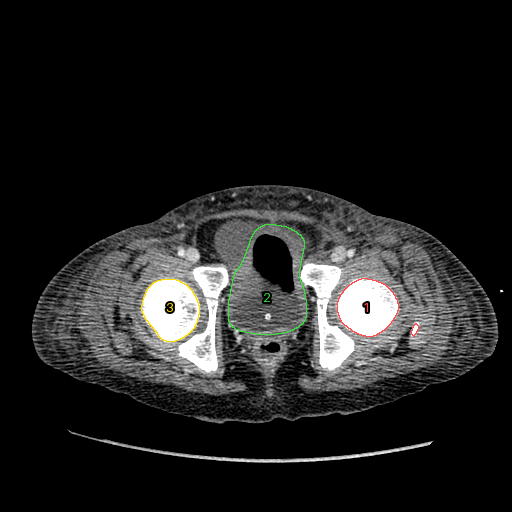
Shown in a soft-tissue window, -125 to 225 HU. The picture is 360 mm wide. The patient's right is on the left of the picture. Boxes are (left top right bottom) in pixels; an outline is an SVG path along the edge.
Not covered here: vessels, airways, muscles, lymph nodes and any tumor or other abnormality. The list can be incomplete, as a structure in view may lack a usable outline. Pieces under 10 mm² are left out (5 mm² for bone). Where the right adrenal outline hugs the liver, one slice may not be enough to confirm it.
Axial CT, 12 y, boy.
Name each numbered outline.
1: left proximal femur
2: urinary bladder
3: right femoral head
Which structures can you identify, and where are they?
- Right femoral head: outline M161 279H176L186 284L192 290L199 305V314L194 328L187 335L175 341L161 339L145 319L141 310L142 300L147 288L153 282Z; about 13.9 cm² on this slice
- Urinary bladder: outline M264 224L291 228L304 240L299 277L305 293L306 317L298 327L276 334L240 331L228 321V299L234 272L244 257L252 234Z; about 34.9 cm² on this slice
- Rectum: (252 338 287 377); about 5.0 cm² on this slice
- Left proximal femur: outline M361 278L372 279L385 284L393 292L398 303L397 313L391 323L384 330L373 336H365L352 331L341 322L337 312V301L340 294L349 284Z; (411 323 418 336); about 14.0 cm² on this slice
- Other bones: outline M203 266L214 268L223 267L227 272L228 278V282L220 290L216 298L214 344L216 359L218 361L217 368L208 372L187 358L179 355L180 352L178 349L181 344L191 337L204 332L207 327L209 317L207 298L192 273L195 268Z; outline M306 264L335 266L341 272L338 283L330 292L328 298L326 319L330 326H336L352 339L354 349L337 367L332 369L324 368L319 363L320 338L317 318V301L319 297L311 285L305 284L302 281L301 271Z
- Outer skin contour: outline M254 185L318 190L379 216L411 224L432 235L461 261L489 298L497 323V336L491 352L462 375L364 411L260 423L239 420L211 423L162 411L122 393L76 379L41 359L32 338L34 310L47 284L70 260L94 243L126 228L150 222L198 196Z